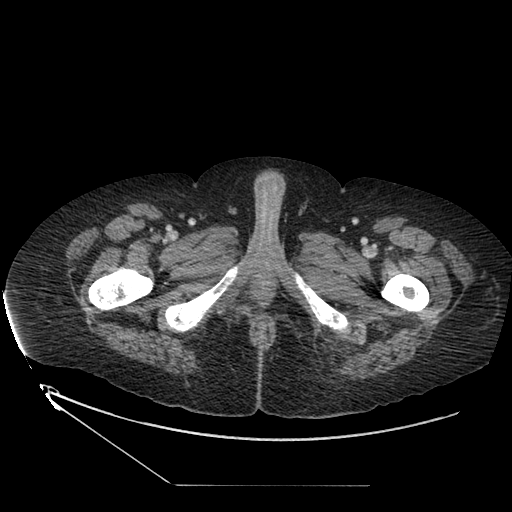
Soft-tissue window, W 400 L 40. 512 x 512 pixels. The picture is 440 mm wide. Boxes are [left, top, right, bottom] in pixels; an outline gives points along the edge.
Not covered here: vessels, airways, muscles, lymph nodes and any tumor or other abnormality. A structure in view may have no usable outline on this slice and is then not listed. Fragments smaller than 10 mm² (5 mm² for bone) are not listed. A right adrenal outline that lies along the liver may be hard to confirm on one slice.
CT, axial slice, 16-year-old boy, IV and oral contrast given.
Outlined structures:
Right proximal femur: [88, 269, 151, 309]
Left proximal femur: [380, 274, 428, 310]
Other bones: outline 233,267 237,268 235,277 194,326 184,331 180,331 171,327 166,322 165,312 168,307 175,304 188,302 211,289; outline 296,275 299,276 303,282 311,288 328,306 345,317 347,324 344,327 338,329 319,319 314,320 312,318 314,312 303,294 303,289 296,282
Outer skin contour: outline 250,156 277,156 306,162 324,169 341,182 377,178 416,188 452,202 486,226 511,254 509,295 487,362 478,370 450,383 363,413 302,419 267,413 219,417 168,407 85,371 37,363 22,352 6,313 2,289 16,254 43,220 67,202 106,184 161,172 193,177 220,162